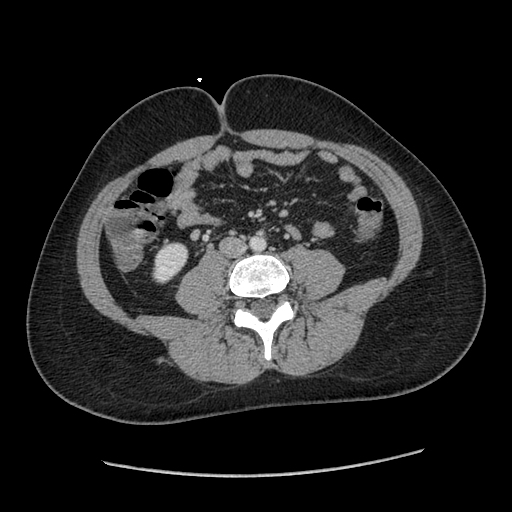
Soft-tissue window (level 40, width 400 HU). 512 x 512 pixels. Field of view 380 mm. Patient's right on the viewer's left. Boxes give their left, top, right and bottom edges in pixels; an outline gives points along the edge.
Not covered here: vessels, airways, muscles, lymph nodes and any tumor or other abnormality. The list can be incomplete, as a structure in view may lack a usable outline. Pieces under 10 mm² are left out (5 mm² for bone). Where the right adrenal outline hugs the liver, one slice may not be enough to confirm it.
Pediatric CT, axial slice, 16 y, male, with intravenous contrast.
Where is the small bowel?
Outline (219, 144) (237, 151) (254, 149) (277, 153) (299, 149) (307, 149) (308, 151) (302, 159) (293, 164) (279, 164) (253, 158) (251, 160) (252, 171) (246, 177) (239, 172) (234, 162) (227, 158) (219, 161) (211, 169) (199, 167) (193, 183) (193, 201) (201, 214) (217, 217) (220, 221) (216, 224) (201, 223) (184, 229) (170, 209) (170, 197) (180, 180) (185, 165); left=283, top=225, right=301, bottom=239; left=312, top=222, right=332, bottom=239; left=318, top=150, right=338, bottom=164; outline (346, 163) (349, 164) (361, 178) (362, 186) (366, 190) (365, 193) (361, 194) (353, 201) (350, 201) (349, 199) (349, 194) (354, 190) (353, 185) (349, 181) (343, 179) (338, 172) (340, 168); area 24.2 cm².
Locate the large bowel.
Outline (166, 164) (173, 165) (178, 176) (165, 200) (165, 215) (159, 232) (145, 245) (139, 265) (130, 272) (124, 272) (118, 265) (105, 233) (106, 217) (117, 196) (139, 172) (152, 166); left=355, top=195, right=383, bottom=242; area 31.7 cm².
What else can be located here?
- Right kidney: left=155, top=243, right=186, bottom=279; area 4.6 cm²
- Bone: left=229, top=255, right=289, bottom=297; outline (286, 302) (289, 304) (293, 312) (293, 315) (291, 318) (282, 321) (274, 330) (271, 341) (270, 357) (269, 359) (267, 359) (264, 356) (264, 342) (259, 333) (250, 327) (237, 326) (234, 321) (235, 314) (238, 310) (247, 311) (260, 322) (266, 323) (271, 319) (274, 312)
- Body surface (skin): outline (261, 74) (301, 78) (339, 94) (415, 155) (438, 179) (463, 217) (483, 267) (485, 303) (470, 347) (453, 367) (431, 383) (381, 399) (263, 407) (161, 425) (111, 421) (68, 404) (45, 383) (34, 365) (28, 347) (26, 312) (46, 236) (87, 157) (113, 122) (153, 94) (170, 88) (193, 86) (219, 97) (236, 82)